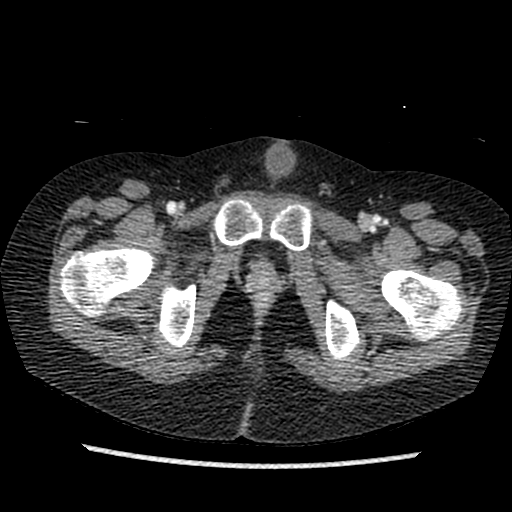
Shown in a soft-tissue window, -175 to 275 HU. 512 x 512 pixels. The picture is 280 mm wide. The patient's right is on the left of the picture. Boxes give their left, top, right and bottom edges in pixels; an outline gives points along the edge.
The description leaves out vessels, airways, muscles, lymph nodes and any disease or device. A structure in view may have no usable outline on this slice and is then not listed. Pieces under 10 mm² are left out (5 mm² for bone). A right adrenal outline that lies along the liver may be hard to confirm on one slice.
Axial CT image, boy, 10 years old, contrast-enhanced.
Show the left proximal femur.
Outline (392, 271) (412, 272) (430, 280) (451, 284) (456, 291) (460, 305) (459, 315) (453, 325) (436, 337) (426, 340) (417, 339) (410, 331) (405, 318) (382, 293) (384, 278).
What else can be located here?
Rectum: left=254, top=294, right=269, bottom=319
Prostate: left=250, top=270, right=276, bottom=292
Right proximal femur: outline (120, 249) (136, 249) (146, 253) (151, 259) (148, 276) (140, 284) (109, 300) (100, 315) (89, 317) (81, 314) (68, 302) (63, 293) (60, 276) (62, 268) (79, 252)
Other bones: left=158, top=285, right=195, bottom=346; left=215, top=200, right=263, bottom=245; left=270, top=205, right=310, bottom=250; left=325, top=301, right=359, bottom=358
Skin surface: outline (260, 136) (308, 141) (376, 170) (409, 170) (452, 178) (489, 196) (510, 217) (510, 298) (489, 359) (476, 384) (464, 398) (420, 419) (340, 442) (301, 447) (269, 447) (242, 440) (203, 443) (156, 435) (106, 417) (58, 393) (28, 369) (1, 298) (0, 260) (1, 251) (34, 195) (61, 171) (96, 156) (118, 152) (184, 155)